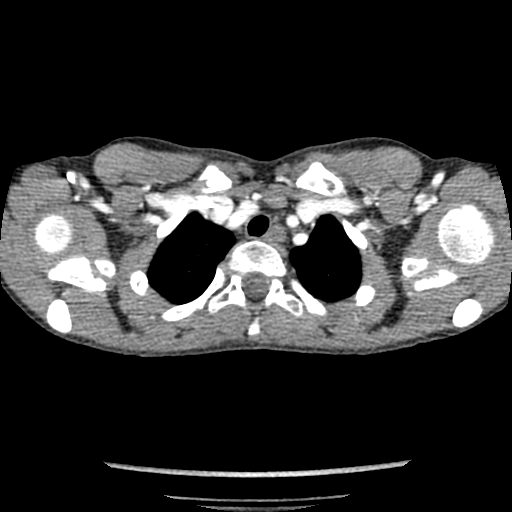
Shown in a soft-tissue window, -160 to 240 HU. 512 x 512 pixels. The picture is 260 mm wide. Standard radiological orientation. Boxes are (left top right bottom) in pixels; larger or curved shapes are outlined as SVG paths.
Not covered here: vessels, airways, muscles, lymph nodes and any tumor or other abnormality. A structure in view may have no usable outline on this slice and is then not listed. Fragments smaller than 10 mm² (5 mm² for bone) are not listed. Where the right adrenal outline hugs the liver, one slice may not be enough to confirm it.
Pediatric CT, axial slice, 8-year-old boy, IV and oral contrast given.
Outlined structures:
Right lung at outline M192 213L228 231L233 237V243L215 265L207 286L189 301L176 303L151 284L148 272L162 243Z; area 12.3 cm². Vertebral canal at (243 273 267 299). The esophagus is at (267 225 283 241). The left lung is at outline M323 216L334 218L359 257L360 273L357 287L351 294L331 301L316 296L304 286L290 258L295 248L308 242Z; area 10.3 cm². The bone is at (35 216 69 252); (47 299 71 332); outline M78 257L86 258L89 262V267L91 270L90 272L93 276L95 278H100L105 282V288L103 290H96L92 292L86 291L82 287L74 285L72 283L61 280H53L48 276V273L63 261Z; (95 260 114 277); (130 271 147 295); (156 210 187 237); outline M218 268L223 273L222 284L206 299L201 308L196 307L187 316L178 320H167L163 316L166 311L174 306L187 304L197 299L213 281Z; (201 165 231 193); outline M233 275H237L240 278V287L244 294L243 304L241 305L236 303H230L222 306L216 311L211 312L208 308L210 301L215 296L220 294L230 284L231 277Z; (231 241 285 275); outline M275 279H277L281 283V288L286 295H292L300 300L301 309L298 313H294L282 307L276 301H272L268 304L266 302V296L270 290V286L273 280Z; outline M293 282H296L308 294L321 304L324 309L322 314L312 313L307 309L303 300L293 288Z; (296 162 341 195); (343 221 367 248); (356 285 374 306); (402 258 427 277); outline M441 269H445L454 274L456 276L455 279L439 287H431L421 290H417L414 287L416 281L423 278L428 279L431 277H436Z; (438 206 492 262); (453 299 481 326). The body surface (skin) is at outline M132 136L217 148L255 158H274L308 146L352 138L382 137L432 156L485 163L496 173L510 210V298L495 314L456 335L366 355L239 350L190 356L140 357L103 351L58 337L32 320L1 289V210L12 180L23 166L32 162L83 154L113 140Z.